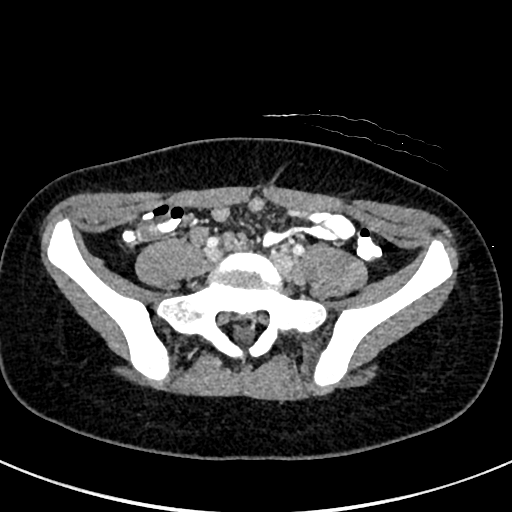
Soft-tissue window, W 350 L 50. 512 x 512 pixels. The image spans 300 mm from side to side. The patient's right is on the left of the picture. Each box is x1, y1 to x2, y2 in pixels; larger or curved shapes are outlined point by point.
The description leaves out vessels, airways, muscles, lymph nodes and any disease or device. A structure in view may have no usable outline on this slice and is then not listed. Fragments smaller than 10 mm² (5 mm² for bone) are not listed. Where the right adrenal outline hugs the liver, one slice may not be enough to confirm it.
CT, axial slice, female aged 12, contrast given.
Structures:
| Organ or tissue | Where |
|---|---|
| Small intestine | x1=209 y1=205 x2=230 y2=227; x1=248 y1=196 x2=264 y2=212; outline [287, 210, 339, 214, 351, 222, 354, 232, 349, 238, 342, 240, 327, 240, 307, 232, 297, 232, 273, 245, 264, 245, 264, 236, 270, 231, 283, 233, 293, 226, 307, 227, 317, 225, 314, 221, 304, 221, 291, 217, 286, 213] |
| Large intestine | outline [163, 203, 173, 203, 183, 207, 185, 216, 178, 227, 168, 235, 158, 240, 139, 245, 125, 246, 120, 238, 121, 232, 130, 228, 141, 215]; x1=356 y1=226 x2=383 y2=262 |
| Bones | outline [65, 219, 69, 222, 82, 259, 92, 272, 118, 294, 137, 300, 144, 306, 153, 332, 166, 351, 168, 370, 163, 378, 150, 378, 134, 366, 126, 337, 117, 322, 78, 283, 50, 261, 47, 252, 53, 230, 58, 222]; outline [236, 253, 257, 254, 267, 259, 280, 278, 279, 292, 293, 300, 320, 304, 325, 310, 324, 319, 309, 331, 279, 327, 269, 348, 254, 356, 249, 349, 268, 327, 269, 312, 266, 309, 245, 313, 221, 310, 215, 315, 215, 324, 241, 351, 241, 355, 231, 356, 199, 333, 177, 330, 158, 313, 164, 300, 188, 296, 207, 288, 220, 264]; outline [434, 240, 443, 245, 451, 274, 368, 331, 355, 347, 344, 374, 336, 382, 318, 384, 314, 378, 316, 366, 332, 338, 334, 327, 342, 312, 373, 305, 398, 291, 418, 270] |
| Skin surface | outline [232, 136, 304, 140, 347, 150, 440, 192, 470, 218, 483, 237, 497, 271, 503, 325, 491, 374, 478, 397, 462, 414, 429, 433, 354, 455, 301, 461, 210, 461, 135, 451, 79, 435, 30, 411, 1, 381, 1, 244, 25, 205, 47, 184, 74, 170, 183, 142] |